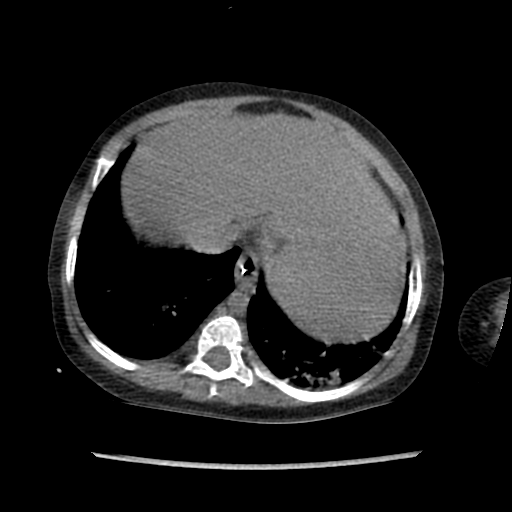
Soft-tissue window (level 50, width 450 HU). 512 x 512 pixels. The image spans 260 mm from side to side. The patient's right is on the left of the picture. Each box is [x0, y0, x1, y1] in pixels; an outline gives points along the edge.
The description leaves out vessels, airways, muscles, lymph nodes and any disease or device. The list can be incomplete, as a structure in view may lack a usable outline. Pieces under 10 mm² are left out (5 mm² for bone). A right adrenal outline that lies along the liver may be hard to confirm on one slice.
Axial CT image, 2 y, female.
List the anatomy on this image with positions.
[{"structure": "spinal canal", "location": ["outline 216,347 224,348 227,350 229,354 228,363 222,369 213,368 209,365 206,360 206,355 209,351"]},
{"structure": "right lung", "location": ["outline 129,149 119,173 119,212 137,249 186,250 208,255 223,254 233,248 239,251 233,265 233,288 180,345 151,359 126,355 105,343 82,316 74,286 78,241 90,201 104,177"]},
{"structure": "left lung", "location": ["outline 260,275 270,295 288,318 304,333 327,345 368,341 388,326 403,300 401,325 381,358 358,377 343,381 335,371 321,378 317,385 295,385 287,378 272,373 248,338 246,310"]},
{"structure": "esophagus", "location": ["outline 245,248 250,248 256,253 259,258 259,266 255,280 249,285 239,286 235,280 235,266"]},
{"structure": "liver", "location": ["outline 207,108 224,113 240,109 324,118 343,132 372,166 401,222 405,265 399,303 379,290 370,270 358,257 329,243 285,243 276,247 263,263 259,250 244,243 235,244 221,253 204,253 184,245 145,241 134,235 122,210 121,179 136,145 136,136 139,132"]},
{"structure": "spleen", "location": ["outline 316,244 329,246 358,260 369,274 374,288 396,306 388,323 377,334 357,342 328,342 302,329 281,307 268,284 266,263 285,246"]},
{"structure": "skeleton", "location": ["[66, 238, 75, 280]", "outline 94,339 123,359 134,364 136,367 133,369 126,369 109,360 93,346 91,340", "[93, 157, 113, 185]", "outline 224,316 233,318 239,327 241,339 236,343 242,348 239,355 243,365 251,371 252,382 250,385 247,386 235,377 213,379 202,373 190,373 185,370 186,367 195,360 199,352 198,345 204,328 213,320 with a hole 220,342 230,350 231,364 228,368 216,372 200,358 207,349", "[211, 388, 215, 394]", "outline 255,368 257,368 262,373 266,373 274,380 284,382 293,388 310,392 321,392 339,389 356,382 358,382 358,384 350,392 336,398 320,401 304,401 287,394 273,383 260,377 256,373", "outline 418,263 421,277 420,298 415,312 410,321 408,322 405,321 405,319 409,316 410,313 408,311 410,274 413,270 413,266"]},
{"structure": "outer skin contour", "location": ["outline 205,82 251,83 335,100 377,127 415,176 433,215 441,243 443,295 427,357 414,380 391,401 337,417 299,423 254,423 206,417 122,401 89,379 65,354 53,321 48,261 56,219 74,175 100,134 121,114 163,92", "[458, 281, 510, 359]"]}]